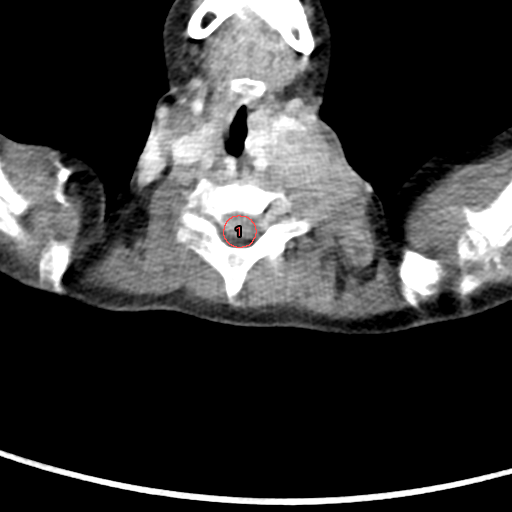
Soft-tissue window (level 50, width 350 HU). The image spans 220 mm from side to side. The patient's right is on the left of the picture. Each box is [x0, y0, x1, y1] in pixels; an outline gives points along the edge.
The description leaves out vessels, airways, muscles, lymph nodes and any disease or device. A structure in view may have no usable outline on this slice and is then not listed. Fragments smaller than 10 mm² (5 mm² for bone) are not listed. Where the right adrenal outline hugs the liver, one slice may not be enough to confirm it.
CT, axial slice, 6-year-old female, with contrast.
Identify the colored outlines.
1: spinal canal
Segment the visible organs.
Spinal canal: [223, 215, 256, 247]. Bones at outline 1,172 13,190 26,203 25,207 20,212 14,213 12,215 18,228 16,234 11,234 1,229; [41, 245, 67, 280]; outline 187,213 208,221 221,241 233,248 246,248 253,245 271,226 283,222 301,221 305,222 307,227 303,232 291,237 275,258 264,256 256,260 246,272 239,289 230,295 226,290 223,276 198,251 204,236 200,231 186,225 183,217; outline 208,0 298,1 303,9 313,46 308,53 295,49 284,40 276,29 254,12 249,12 245,20 232,14 208,35 201,38 193,37 188,31 190,19 202,2; outline 202,180 206,180 214,186 251,183 266,192 280,194 281,197 272,200 257,214 231,211 217,219 205,210 196,192; [231, 78, 264, 94]; [401, 252, 437, 301]; outline 509,184 511,191 510,239 484,255 472,258 463,257 459,251 458,239 470,228 466,213 468,211 480,212 487,209; [462, 278, 474, 290]. Skin surface at outline 178,0 323,1 333,39 328,90 331,110 348,149 385,186 398,183 427,158 448,146 510,128 510,304 464,319 386,334 354,336 293,328 234,326 165,311 113,311 37,293 1,279 1,126 46,128 88,161 108,183 119,182 132,167 142,147 162,89 162,32 170,1.